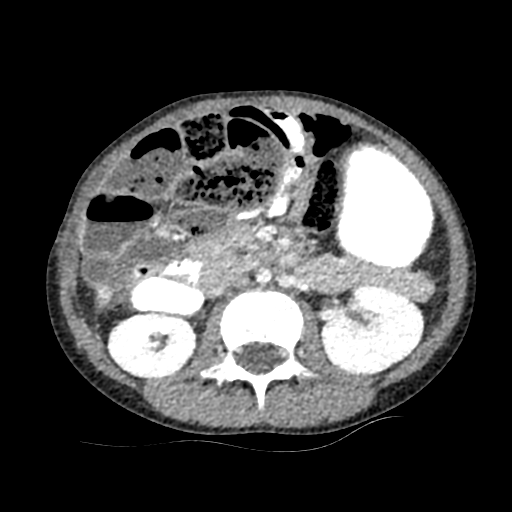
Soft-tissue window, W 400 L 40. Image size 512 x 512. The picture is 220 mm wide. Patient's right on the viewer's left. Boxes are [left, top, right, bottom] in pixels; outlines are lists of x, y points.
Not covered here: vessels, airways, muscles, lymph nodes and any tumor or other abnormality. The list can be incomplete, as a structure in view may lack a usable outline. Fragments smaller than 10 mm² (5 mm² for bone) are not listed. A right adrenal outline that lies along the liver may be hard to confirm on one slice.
Axial CT image, 7 y, boy, contrast-enhanced.
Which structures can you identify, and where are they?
| Structure | Location |
|---|---|
| Large bowel | outline 207,112 251,120 280,141 285,151 285,166 279,186 270,199 238,212 230,223 188,239 179,254 156,276 143,278 135,285 130,292 130,306 112,306 116,293 105,286 90,287 80,270 88,200 109,171 145,134 171,122; outline 299,111 334,115 349,121 353,127 351,144 339,159 340,193 334,223 323,235 312,235 289,219 293,208 292,191 306,171 304,152 307,136 297,118 |
| Liver | [95, 287, 114, 310] |
| Right kidney | outline 150,313 181,318 191,326 195,334 195,347 190,357 178,371 170,375 135,375 116,364 108,351 108,336 119,322 134,315 |
| Small bowel | outline 256,243 270,246 274,252 271,267 259,265 254,270 250,287 234,289 227,277 216,279 206,288 205,299 200,309 191,316 157,310 136,311 133,308 133,293 139,283 156,278 180,255 194,258 207,270 214,271 232,266 248,257 255,251; outline 241,104 270,105 285,109 293,115 304,135 303,173 290,190 287,212 278,217 258,218 250,223 234,222 234,219 239,214 267,204 277,195 284,179 288,158 283,143 259,122 249,117 230,115 226,112 230,106 |
| Pancreas | [185, 224, 253, 268]; outline 345,254 375,268 385,270 409,268 414,271 426,271 435,278 435,287 426,301 418,302 398,291 375,284 361,284 343,291 325,293 306,284 297,274 297,267 306,258 |
| Duodenum | [208, 279, 229, 297]; [274, 249, 299, 266] |
| Vertebral canal | [242, 344, 274, 373] |
| Left kidney | outline 361,286 387,290 405,297 422,317 421,335 416,346 393,365 368,374 351,373 334,365 322,340 325,325 336,317 345,316 361,324 367,324 375,318 374,313 360,307 356,301 355,292 |
| Stomach | outline 360,143 386,146 416,175 433,207 429,239 421,254 407,265 395,268 374,265 353,256 338,241 342,159 |
| Bone | outline 254,291 278,292 289,297 297,305 303,321 291,355 304,372 271,380 265,388 261,404 249,381 220,381 203,374 221,363 229,354 240,367 255,375 270,372 290,356 283,347 268,341 250,341 232,351 227,347 220,330 224,310 239,295 |
| Body surface (skin) | outline 264,91 303,92 354,108 396,131 427,158 455,198 471,237 476,265 473,308 461,342 436,376 409,399 371,421 316,435 185,433 148,420 114,402 72,364 57,339 48,310 48,259 78,182 92,161 110,144 179,100 211,93 |